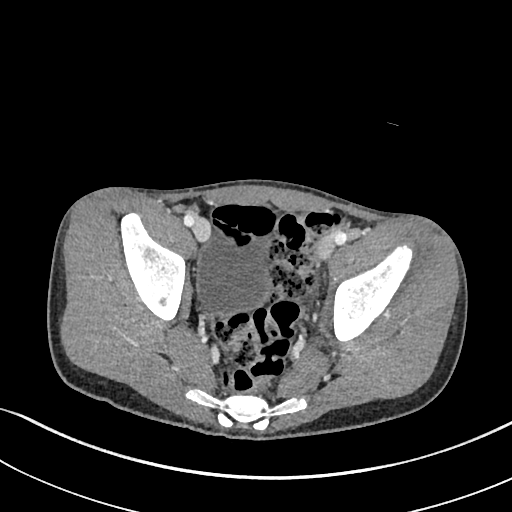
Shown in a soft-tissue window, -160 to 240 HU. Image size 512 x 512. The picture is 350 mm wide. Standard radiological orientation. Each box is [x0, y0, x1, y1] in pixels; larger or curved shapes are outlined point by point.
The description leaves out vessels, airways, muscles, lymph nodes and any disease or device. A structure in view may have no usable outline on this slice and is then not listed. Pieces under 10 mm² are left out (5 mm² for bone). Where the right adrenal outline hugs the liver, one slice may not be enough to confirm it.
Axial CT, male, 16 years old, with contrast.
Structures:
| Label | Position |
|---|---|
| Small intestine | outline 228,203 265,205 275,210 277,219 270,235 257,239 242,248 233,247 227,243 212,227 209,214 213,206 |
| Large intestine | outline 312,211 336,212 341,221 315,243 315,277 285,371 263,387 247,368 224,360 214,336 214,324 224,316 253,310 266,303 272,291 267,249 276,224 287,212 302,215 |
| Urinary bladder | outline 214,234 237,250 258,240 267,240 264,261 270,291 261,304 229,313 204,314 200,311 196,297 196,257 200,246 |
| Rectum | outline 225,366 239,367 248,371 256,381 259,387 259,391 251,393 230,393 222,389 220,384 220,370 |
| Bones | outline 130,213 139,217 147,234 156,243 179,255 184,261 184,283 180,302 175,315 169,320 156,315 143,302 128,270 121,224 122,219; outline 191,390 200,390 218,400 225,400 232,396 254,396 263,400 269,408 273,408 292,398 297,401 302,398 305,401 306,406 303,409 299,409 294,412 281,413 268,417 266,415 262,415 251,421 242,422 218,406 206,406 190,399 186,394; [218, 413, 232, 426]; [253, 419, 268, 429]; outline 404,246 411,250 411,258 408,268 388,303 361,333 349,340 339,340 333,325 335,293 339,285 373,269 398,247 |
| Skin surface | outline 233,180 277,180 299,184 375,210 421,216 444,230 457,248 465,271 467,316 455,367 445,386 430,402 412,413 366,429 303,439 256,442 201,435 148,421 89,397 60,377 50,353 46,308 54,244 70,207 91,192 114,186 171,191 |